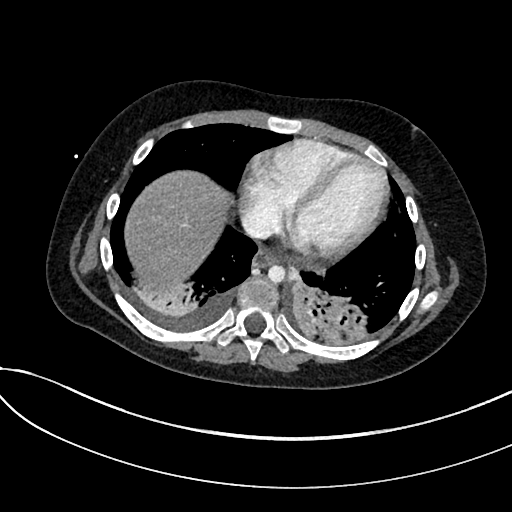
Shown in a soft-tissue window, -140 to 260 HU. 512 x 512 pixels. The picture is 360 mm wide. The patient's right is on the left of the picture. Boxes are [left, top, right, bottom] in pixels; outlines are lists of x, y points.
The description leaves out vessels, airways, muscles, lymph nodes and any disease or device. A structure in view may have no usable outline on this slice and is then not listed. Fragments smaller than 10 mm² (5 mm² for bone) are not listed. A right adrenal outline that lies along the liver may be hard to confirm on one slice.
Pediatric CT, axial slice, 12 y, male, contrast given.
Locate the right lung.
Outline 208,124 260,128 283,134 286,140 254,153 233,188 204,171 187,167 171,169 147,183 133,199 123,222 123,247 131,268 129,279 125,281 114,265 110,231 132,173 167,134; outline 227,227 246,236 256,246 256,251 249,265 249,274 241,282 224,291 219,291 214,287 206,289 203,283 198,288 196,286 198,280 193,277 216,248.
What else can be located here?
Liver: outline 176,170 199,172 232,192 234,197 219,239 199,266 175,290 147,293 126,250 125,222 145,188 157,178
Heart: outline 292,140 312,140 349,150 374,161 385,173 388,204 383,218 368,236 339,259 318,260 290,251 279,241 251,237 240,221 239,195 248,162 256,154
Spinal canal: [244, 312, 265, 332]
Esophagus: [252, 250, 273, 268]
Left lung: outline 391,180 403,194 415,234 415,267 411,287 394,316 379,329 370,331 367,316 349,297 308,285 302,278 302,272 324,275 375,230 386,217
Bones: [100, 238, 112, 269]; [106, 194, 119, 218]; outline 116,294 124,299 140,315 154,325 177,334 194,332 205,328 216,322 228,310 231,310 233,314 233,321 231,324 226,325 210,339 161,341 149,337 134,325 118,304; outline 149,140 151,140 152,142 147,154 138,163 134,163 133,158 137,150 145,142; outline 249,307 257,307 263,312 268,312 274,320 282,315 298,334 320,345 342,347 375,340 377,344 357,357 351,359 334,359 294,347 274,325 274,330 287,346 287,350 282,352 272,339 261,336 267,323 258,309 249,313 243,319 245,335 236,334 225,345 220,344 218,339 236,325 238,314; outline 245,340 258,341 261,343 254,359 251,358 251,354 245,343; [268, 117, 301, 132]; outline 370,146 372,146 381,154 386,162 385,165 378,163 365,153; outline 416,288 418,290 417,299 409,313 403,319 401,319 399,313 400,307 408,294; [406, 197, 417, 221]; [415, 245, 425, 268]; [422, 292, 436, 307]
Skin surface: outline 190,80 227,82 299,98 343,98 369,102 401,115 431,139 465,191 479,224 485,252 485,285 481,298 457,332 440,349 398,375 366,385 338,389 251,387 192,377 156,365 73,322 59,310 48,288 46,260 56,216 79,160 112,119 131,103 163,86